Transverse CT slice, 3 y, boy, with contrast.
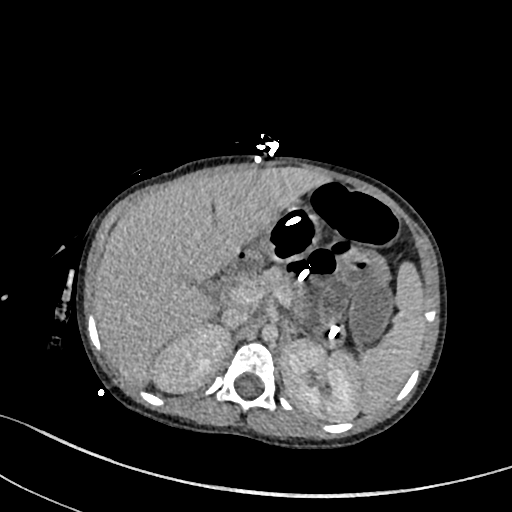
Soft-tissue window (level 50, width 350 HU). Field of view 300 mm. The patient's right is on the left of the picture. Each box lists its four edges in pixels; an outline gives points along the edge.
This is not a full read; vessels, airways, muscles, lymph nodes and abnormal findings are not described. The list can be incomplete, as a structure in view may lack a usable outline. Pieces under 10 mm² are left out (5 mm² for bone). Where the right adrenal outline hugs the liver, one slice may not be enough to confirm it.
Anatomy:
The spinal canal is at left=235, top=372, right=264, bottom=398. Liver: outline (290, 166) (320, 172) (331, 179) (279, 211) (223, 269) (205, 283) (213, 314) (159, 348) (151, 360) (147, 385) (140, 388) (131, 385) (113, 365) (102, 345) (94, 309) (96, 271) (108, 236) (119, 217) (140, 199) (182, 182) (231, 171); 82.2 cm². The spleen is at outline (404, 262) (411, 263) (415, 268) (423, 291) (424, 329) (421, 346) (411, 371) (397, 391) (377, 409) (365, 413) (362, 410) (364, 380) (359, 359) (363, 353) (375, 348) (382, 341) (393, 324) (399, 311) (398, 273); 17.3 cm². Stomach: left=260, top=205, right=321, bottom=260; 8.4 cm². Pancreas: left=249, top=266, right=299, bottom=299; 3.6 cm². Duodenum: left=225, top=242, right=265, bottom=276; 3.0 cm². Small intestine at outline (334, 237) (382, 254) (392, 276) (391, 279) (369, 277) (356, 288) (347, 308) (345, 343) (342, 347) (329, 349) (298, 322) (296, 315) (301, 292) (282, 265); 22.4 cm². Large intestine at outline (335, 180) (350, 188) (368, 192) (395, 210) (401, 221) (401, 229) (398, 237) (390, 245) (373, 248) (351, 241) (333, 230) (308, 206) (306, 198) (313, 189); left=349, top=278, right=392, bottom=346; 22.4 cm². Right kidney: outline (206, 323) (222, 326) (231, 338) (225, 357) (215, 374) (207, 383) (194, 391) (173, 393) (159, 388) (153, 379) (153, 365) (159, 353) (183, 333); 13.3 cm². Left kidney at outline (299, 338) (316, 342) (328, 354) (343, 349) (355, 359) (361, 372) (360, 404) (355, 417) (345, 422) (324, 422) (303, 414) (294, 406) (282, 377) (281, 353) (287, 343); 18.5 cm². Bones: left=89, top=319, right=99, bottom=346; left=142, top=393, right=161, bottom=405; outline (250, 344) (261, 345) (271, 356) (273, 365) (274, 403) (272, 408) (258, 405) (244, 408) (236, 401) (219, 398) (216, 391) (208, 392) (216, 379) (222, 378) (226, 374) (238, 351) (242, 347) with a hole (243, 371) (254, 374) (257, 373) (265, 385) (264, 392) (249, 402) (244, 401) (235, 392) (233, 387) (233, 380); left=281, top=400, right=289, bottom=409; left=325, top=424, right=350, bottom=432; left=399, top=373, right=417, bottom=398; left=427, top=312, right=433, bottom=319. Skin surface: outline (256, 153) (271, 157) (286, 154) (325, 162) (377, 180) (420, 216) (439, 249) (445, 274) (447, 318) (443, 346) (433, 375) (417, 401) (399, 420) (354, 445) (332, 449) (294, 449) (267, 445) (237, 435) (197, 433) (166, 425) (128, 409) (108, 393) (84, 349) (74, 300) (77, 294) (76, 270) (84, 235) (97, 213) (126, 188) (149, 176) (201, 158).